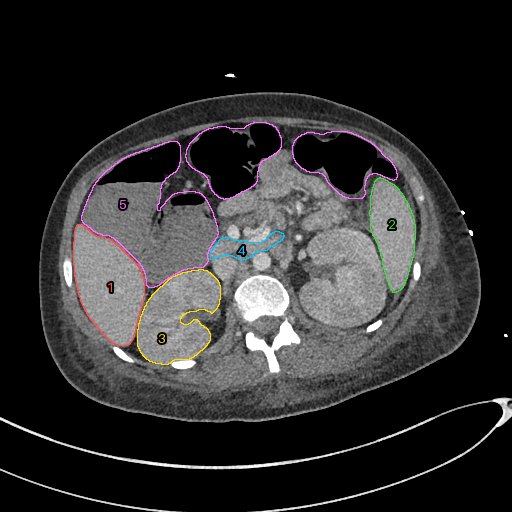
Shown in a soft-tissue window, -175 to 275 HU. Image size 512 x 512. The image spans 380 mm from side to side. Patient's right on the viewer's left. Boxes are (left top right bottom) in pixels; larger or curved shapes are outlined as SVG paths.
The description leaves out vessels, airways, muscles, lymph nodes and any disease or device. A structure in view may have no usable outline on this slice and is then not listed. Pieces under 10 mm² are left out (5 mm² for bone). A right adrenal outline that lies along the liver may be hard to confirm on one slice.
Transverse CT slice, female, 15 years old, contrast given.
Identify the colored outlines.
1: liver
2: spleen
3: right kidney
4: duodenum
5: large intestine
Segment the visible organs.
[{"structure": "spinal canal", "location": ["(252 315 278 336)"]},
{"structure": "liver", "location": ["outline M77 224L97 236L112 240L141 270L143 302L133 338L127 345L112 343L89 318L80 301L73 265Z"]},
{"structure": "spleen", "location": ["outline M379 177L399 189L409 205L415 224L413 257L405 283L396 292L390 289L378 245L370 229V195L374 181Z"]},
{"structure": "duodenum", "location": ["outline M274 231H279L283 233L284 236L280 241L271 246L267 250L257 251L250 257L243 260L227 254L214 259H210V252L212 248L222 237L225 236L239 241L244 240L248 242H261Z"]},
{"structure": "small intestine", "location": ["outline M283 149L291 152L293 167L304 174L320 178L343 202L346 208L343 220L315 231L303 230L301 223L315 203L313 195L306 189L290 192L257 224L239 226L232 216L220 218L217 214L218 203L233 199L255 187L259 182L260 165Z"]},
{"structure": "large intestine", "location": ["outline M168 141L179 143L180 162L177 170L161 185L157 209L174 193L199 192L213 212L218 234L203 267L184 269L159 285L148 287L140 264L112 237L97 233L84 224L81 215L93 185L107 169L130 154Z", "outline M253 122H266L275 126L281 137V147L260 163L257 181L253 186L233 197L220 198L211 190L207 178L188 164L186 149L199 133L208 128H243Z", "outline M331 131L351 132L370 141L392 162L397 173L396 179L392 180L376 173L370 174L365 181L364 196L348 198L339 194L321 173L301 168L293 158L294 140L306 132L323 134Z"]},
{"structure": "right kidney", "location": ["outline M198 269L207 270L218 280L219 304L212 313L204 309L190 311L180 321L187 324L197 319L208 329L209 342L189 359H175L168 364L149 361L137 346L138 323L146 302L172 276Z"]},
{"structure": "left kidney", "location": ["outline M336 227L354 229L368 236L375 246L386 283V300L381 311L368 321L349 328L335 327L310 316L299 302L300 290L310 280L320 278L336 282L337 264L317 263L309 257L307 250L313 237Z"]},
{"structure": "skeleton", "location": ["(64 260 71 285)", "(113 347 132 361)", "(172 360 194 369)", "(234 275 289 321)", "outline M286 320L299 338V342H292L290 344L282 345L273 351L279 366V370L277 372H271L266 355L261 350H251L247 346L246 334L251 332L255 337L262 339L269 347H271L274 338L279 333V327Z", "(367 320 381 331)", "(413 263 420 279)"]},
{"structure": "outer skin contour", "location": ["outline M252 92L305 94L359 110L395 129L425 155L451 192L473 241L480 293L471 329L449 354L405 377L331 407L281 419L218 423L180 421L124 411L86 396L58 368L46 341L40 310L42 237L50 208L62 183L94 146L147 116L196 100Z"]}]